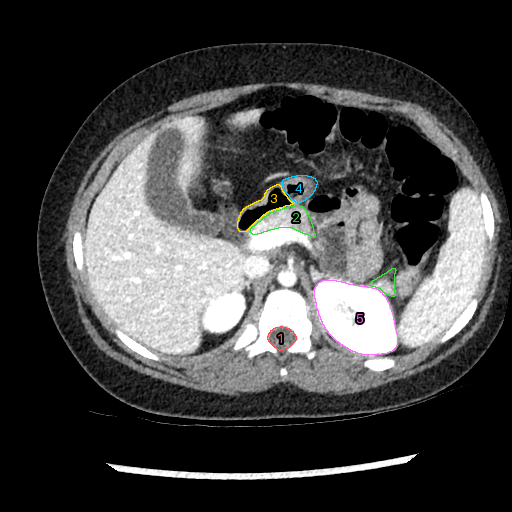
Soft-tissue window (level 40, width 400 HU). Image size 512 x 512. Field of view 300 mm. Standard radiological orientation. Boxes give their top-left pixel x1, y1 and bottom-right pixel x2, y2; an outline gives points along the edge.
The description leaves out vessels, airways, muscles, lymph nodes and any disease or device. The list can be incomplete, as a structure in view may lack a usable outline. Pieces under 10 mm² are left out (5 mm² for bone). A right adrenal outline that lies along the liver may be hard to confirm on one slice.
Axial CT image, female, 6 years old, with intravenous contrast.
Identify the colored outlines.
1: vertebral canal
2: pancreas
3: duodenum
4: stomach
5: left kidney
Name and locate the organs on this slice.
| Organ or tissue | Where |
|---|---|
| Liver | outline [157, 130, 145, 153, 140, 189, 141, 200, 148, 212, 171, 228, 228, 242, 243, 255, 243, 276, 233, 289, 218, 293, 205, 303, 198, 316, 199, 343, 185, 354, 153, 349, 116, 325, 98, 301, 85, 265, 86, 231, 96, 198, 125, 156]; outline [192, 116, 200, 116, 203, 118, 203, 135, 197, 167, 188, 184, 186, 186, 183, 186, 180, 183, 180, 167, 187, 149, 187, 137, 184, 131, 178, 126, 166, 125, 175, 120]; x1=225 y1=107 x2=262 y2=129 |
| Gallbladder | outline [168, 126, 178, 128, 185, 135, 186, 144, 179, 162, 177, 177, 188, 200, 198, 211, 216, 213, 223, 219, 220, 231, 214, 235, 204, 235, 165, 223, 144, 203, 142, 192, 148, 150, 156, 134] |
| Right kidney | x1=200 y1=291 x2=245 y2=333 |
| Large bowel | outline [217, 176, 225, 176, 229, 178, 233, 183, 234, 201, 239, 211, 235, 223, 232, 226, 225, 225, 225, 218, 217, 208, 220, 202, 220, 198, 211, 190, 211, 180]; outline [308, 92, 335, 104, 378, 110, 385, 113, 391, 123, 405, 122, 457, 164, 460, 183, 446, 199, 440, 223, 441, 234, 425, 262, 419, 282, 404, 300, 396, 296, 396, 273, 402, 260, 393, 237, 394, 224, 388, 217, 389, 200, 398, 186, 389, 174, 384, 151, 381, 148, 363, 149, 336, 133, 322, 155, 305, 155, 293, 145, 285, 144, 279, 131, 259, 125, 260, 113, 274, 107, 281, 95] |
| Duodenum | outline [276, 184, 279, 184, 281, 186, 284, 193, 293, 203, 267, 212, 246, 231, 239, 231, 237, 228, 237, 221, 242, 209, 260, 200, 264, 196, 266, 190] |
| Right adrenal | x1=237 y1=279 x2=250 y2=291 |
| Pancreas | outline [295, 205, 302, 206, 306, 210, 313, 226, 313, 230, 315, 233, 314, 237, 311, 237, 291, 227, 279, 227, 257, 234, 252, 234, 250, 232, 250, 228, 270, 212]; outline [391, 268, 395, 268, 396, 270, 394, 274, 394, 296, 388, 295, 379, 288, 369, 285, 369, 283, 372, 280, 385, 273] |
| Vertebral canal | x1=267 y1=326 x2=296 y2=350 |
| Stomach | x1=281 y1=175 x2=317 y2=203 |
| Small bowel | outline [353, 183, 367, 187, 382, 204, 378, 222, 384, 261, 379, 273, 365, 283, 330, 277, 317, 264, 312, 255, 317, 233, 306, 206, 306, 202, 318, 194, 337, 194, 344, 186] |
| Left adrenal | x1=310 y1=264 x2=324 y2=282 |
| Left kidney | outline [322, 280, 367, 286, 382, 292, 393, 314, 397, 333, 396, 347, 387, 353, 361, 354, 336, 341, 325, 329, 316, 308, 314, 288] |
| Spleen | outline [464, 187, 477, 192, 485, 225, 487, 255, 481, 284, 468, 306, 444, 332, 427, 343, 405, 348, 399, 341, 397, 318, 421, 282, 434, 270, 439, 250, 448, 235, 450, 201, 455, 192] |
| Bone | x1=73 y1=233 x2=83 y2=269; outline [118, 330, 154, 354, 157, 357, 157, 359, 144, 357, 129, 348, 118, 336]; outline [283, 289, 299, 294, 308, 307, 306, 316, 311, 323, 309, 349, 306, 352, 291, 352, 288, 350, 297, 339, 297, 336, 286, 325, 275, 327, 267, 335, 268, 341, 276, 350, 275, 352, 266, 350, 250, 356, 246, 346, 235, 349, 237, 340, 248, 324, 252, 324, 256, 328, 257, 335, 255, 338, 259, 337, 259, 317, 266, 300, 272, 292]; x1=280 y1=369 x2=286 y2=375; x1=308 y1=353 x2=313 y2=358; x1=365 y1=359 x2=394 y2=371; outline [473, 300, 476, 301, 476, 307, 466, 324, 455, 334, 442, 341, 441, 339, 445, 335, 445, 333]; outline [482, 194, 484, 194, 487, 198, 493, 214, 494, 221, 491, 238, 487, 234, 486, 230, 481, 202] |
| Body surface (skin) | outline [250, 42, 334, 44, 369, 50, 399, 60, 446, 89, 465, 110, 483, 140, 510, 213, 510, 297, 499, 329, 485, 352, 460, 379, 433, 397, 390, 411, 340, 417, 261, 421, 163, 417, 131, 407, 106, 391, 78, 362, 58, 331, 42, 288, 36, 241, 46, 188, 69, 143, 103, 99, 143, 69, 191, 50] |